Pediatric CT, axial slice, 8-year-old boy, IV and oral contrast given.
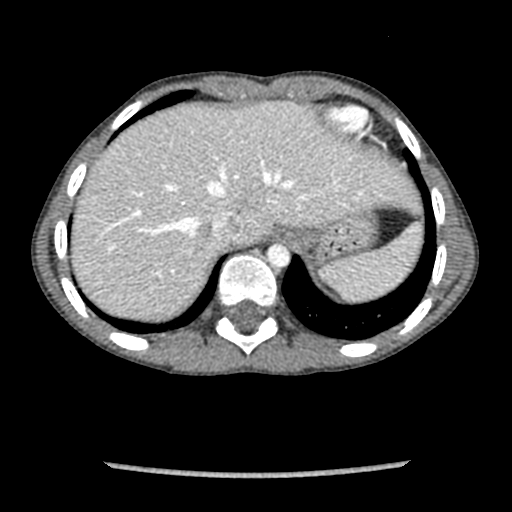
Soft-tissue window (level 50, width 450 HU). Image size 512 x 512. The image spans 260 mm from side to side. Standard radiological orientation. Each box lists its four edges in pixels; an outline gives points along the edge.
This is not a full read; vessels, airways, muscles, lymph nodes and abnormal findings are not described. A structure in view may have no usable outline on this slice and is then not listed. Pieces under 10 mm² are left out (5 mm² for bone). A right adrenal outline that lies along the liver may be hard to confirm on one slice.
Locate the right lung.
At left=111, top=319, right=149, bottom=332; outline (183, 90) (188, 90) (190, 92) (190, 95) (170, 105) (166, 105) (164, 107) (155, 109) (150, 113) (146, 113) (141, 116) (138, 115) (141, 111) (158, 100) (175, 92); outline (214, 273) (216, 274) (215, 288) (210, 299) (205, 306) (190, 321) (182, 324) (179, 323) (179, 320) (200, 297) (200, 295) (206, 288).
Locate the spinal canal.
Outline (243, 302) (250, 302) (254, 304) (259, 311) (258, 324) (253, 329) (250, 330) (239, 329) (234, 323) (232, 316) (232, 312) (235, 307).
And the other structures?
Liver: outline (252, 100) (299, 102) (337, 132) (390, 153) (409, 171) (422, 213) (418, 215) (391, 207) (367, 209) (337, 219) (311, 233) (277, 223) (263, 241) (219, 254) (195, 298) (172, 318) (134, 321) (114, 317) (99, 309) (79, 287) (70, 263) (75, 205) (94, 161) (128, 127) (164, 108) (185, 102)
Esophagus: left=273, top=226, right=288, bottom=238
Left lung: outline (406, 152) (413, 157) (427, 189) (435, 226) (435, 256) (421, 297) (399, 321) (367, 337) (337, 337) (313, 329) (298, 318) (282, 291) (284, 277) (294, 257) (301, 261) (309, 280) (323, 296) (338, 306) (346, 307) (363, 306) (388, 296) (416, 269) (426, 243) (426, 209) (422, 190) (410, 170)
Stomach: outline (371, 210) (378, 213) (381, 221) (381, 234) (377, 243) (371, 249) (340, 257) (323, 264) (319, 264) (314, 260) (311, 248) (311, 240) (314, 234) (335, 222)
Spleen: outline (417, 220) (421, 222) (423, 229) (423, 240) (417, 260) (410, 272) (385, 294) (368, 301) (345, 301) (321, 279) (319, 272) (326, 265) (343, 258) (375, 251) (391, 242)
Heart: outline (347, 106) (368, 107) (369, 114) (364, 127) (360, 131) (346, 131) (329, 121) (322, 114) (322, 111) (325, 109)
Skeleton: outline (59, 221) (62, 221) (66, 228) (66, 249) (64, 256) (61, 258) (56, 251) (54, 242) (55, 227); outline (63, 278) (66, 278) (72, 284) (83, 302) (85, 312) (87, 315) (86, 317) (80, 314) (67, 298) (62, 286); left=67, top=164, right=85, bottom=196; outline (115, 332) (139, 337) (145, 340) (147, 347) (144, 350) (129, 350) (127, 348) (122, 347) (110, 338) (110, 336); left=113, top=101, right=140, bottom=128; outline (222, 318) (226, 318) (233, 326) (234, 330) (243, 336) (251, 336) (256, 333) (260, 325) (268, 318) (272, 318) (274, 320) (277, 329) (272, 336) (257, 344) (249, 353) (247, 353) (240, 346) (218, 333) (216, 327) (218, 325) (218, 322); outline (246, 255) (261, 260) (273, 276) (276, 290) (273, 301) (269, 304) (261, 305) (250, 298) (244, 298) (235, 303) (226, 304) (221, 299) (220, 277) (224, 266) (230, 259); outline (353, 343) (370, 343) (375, 346) (375, 349) (372, 352) (363, 356) (352, 357) (344, 355) (341, 352) (341, 349) (345, 345); left=396, top=119, right=419, bottom=156; outline (427, 299) (429, 299) (431, 305) (426, 314) (409, 331) (402, 334) (400, 333) (400, 331) (405, 327) (405, 322) (409, 316) (423, 301); left=432, top=188, right=445, bottom=224; left=432, top=245, right=446, bottom=284
Outer skin contour: outline (301, 70) (348, 76) (381, 92) (406, 116) (441, 164) (465, 207) (478, 246) (475, 277) (456, 308) (429, 332) (385, 359) (353, 369) (304, 375) (169, 373) (118, 357) (67, 323) (51, 305) (36, 279) (31, 242) (50, 189) (79, 144) (136, 93) (159, 80) (204, 71) (275, 74)